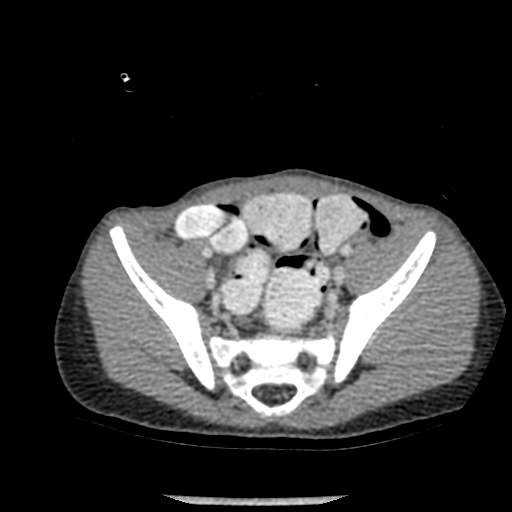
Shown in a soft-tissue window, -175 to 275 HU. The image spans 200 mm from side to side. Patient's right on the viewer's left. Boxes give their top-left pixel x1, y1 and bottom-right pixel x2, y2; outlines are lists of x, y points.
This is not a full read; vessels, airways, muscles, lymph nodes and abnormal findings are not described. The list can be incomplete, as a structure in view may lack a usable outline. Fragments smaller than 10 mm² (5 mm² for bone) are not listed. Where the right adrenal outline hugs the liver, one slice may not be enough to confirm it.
Axial CT image, male aged 3, with intravenous and oral contrast.
Structures:
| Label | Position |
|---|---|
| Large intestine | outline [272, 191, 294, 191, 313, 196, 337, 192, 355, 194, 379, 207, 393, 223, 387, 239, 373, 241, 356, 235, 327, 258, 331, 283, 319, 311, 306, 326, 289, 333, 272, 328, 256, 314, 246, 317, 230, 315, 220, 300, 220, 263, 213, 247, 202, 238, 180, 239, 171, 230, 177, 214, 189, 206, 206, 202, 238, 203] |
| Bones | outline [116, 226, 122, 229, 134, 258, 144, 272, 167, 294, 188, 303, 195, 310, 201, 339, 213, 372, 212, 388, 204, 385, 194, 373, 169, 327, 139, 292, 125, 270, 110, 235, 110, 230]; outline [330, 335, 334, 340, 334, 349, 326, 365, 320, 364, 317, 357, 305, 349, 290, 363, 308, 376, 318, 367, 323, 368, 326, 376, 323, 382, 292, 410, 278, 415, 265, 415, 255, 410, 236, 395, 224, 380, 225, 374, 239, 379, 259, 365, 243, 350, 227, 366, 220, 366, 210, 346, 213, 337, 232, 341, 252, 341, 268, 337, 306, 341, 320, 340] with a hole [263, 382, 292, 383, 298, 391, 289, 402, 269, 408, 250, 393, 254, 385]; outline [429, 231, 434, 233, 435, 243, 417, 281, 371, 334, 373, 336, 345, 377, 336, 381, 335, 367, 340, 353, 340, 343, 349, 319, 350, 306, 359, 296, 385, 283] |
| Skin surface | outline [288, 169, 336, 176, 386, 196, 430, 206, 446, 215, 464, 234, 491, 274, 504, 307, 489, 359, 466, 399, 453, 410, 431, 419, 332, 441, 178, 434, 119, 421, 82, 406, 70, 394, 60, 376, 54, 351, 54, 330, 64, 290, 95, 226, 114, 210, 161, 204, 208, 182] |